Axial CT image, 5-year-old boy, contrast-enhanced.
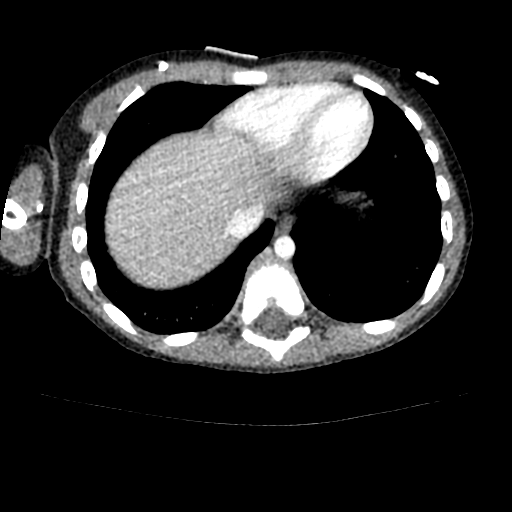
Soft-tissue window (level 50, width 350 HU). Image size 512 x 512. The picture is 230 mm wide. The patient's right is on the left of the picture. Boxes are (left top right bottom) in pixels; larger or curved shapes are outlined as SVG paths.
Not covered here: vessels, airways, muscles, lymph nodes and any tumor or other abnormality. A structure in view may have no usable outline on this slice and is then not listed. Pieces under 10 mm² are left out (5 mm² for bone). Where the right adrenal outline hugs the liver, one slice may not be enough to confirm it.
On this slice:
| Organ or tissue | Where |
|---|---|
| Spinal canal | (257 308 286 336) |
| Right lung | outline M174 82L243 86L246 91L198 127L172 131L154 140L137 153L117 176L107 194L102 216L103 243L117 271L141 290L156 293L180 290L199 282L222 265L267 221L273 230L266 245L245 267L239 291L218 321L203 329L157 333L136 323L102 290L88 252L86 206L94 166L120 115L150 90Z |
| Left lung | outline M367 90L397 107L423 145L431 163L439 199L441 246L425 286L408 307L390 317L346 321L329 315L308 296L294 266L296 242L292 231L302 212L313 204H323L336 210L348 222L354 235L371 238L382 231L384 218L376 195L367 184L343 178L368 147L374 130V110L366 96Z |
| Heart | outline M299 82L330 83L355 90L366 99L372 115L369 137L363 148L327 179L312 185L296 183L272 171L223 140L213 128L218 115L245 94L268 86Z |
| Esophagus | (275 212 292 233) |
| Liver | outline M201 130L211 132L303 190L285 209L252 205L236 211L227 223L226 233L234 236L237 244L195 279L168 288L141 285L122 271L108 246L105 222L112 192L132 163L155 144L170 136Z; (332 191 372 209) |
| Bones | (2 199 27 229); (71 227 86 252); (75 183 87 212); (80 261 95 290); (89 133 105 163); (103 304 135 333); outline M137 86L141 88L143 93L119 111L118 110L122 102Z; (164 332 196 346); (233 71 266 83); (241 264 303 323); outline M299 327H306L308 328L309 332L301 340L291 345L283 353L279 360L274 359L266 349L260 346H256L245 340L242 335L244 330L248 329L252 333L264 337L266 339L274 341H283L295 328Z; (354 75 384 94); (363 320 394 334); (405 107 421 129); (421 264 444 303); (425 140 438 161); (436 176 449 200); (441 212 452 241) |
| Skin surface | outline M208 47L251 61L261 55L303 50L348 52L395 68L416 87L456 156L466 183L472 216L471 241L459 283L444 305L423 325L383 349L328 365L281 373L230 371L165 361L133 351L79 312L45 273H1V204L24 153L49 133L78 96L113 70L157 52Z |